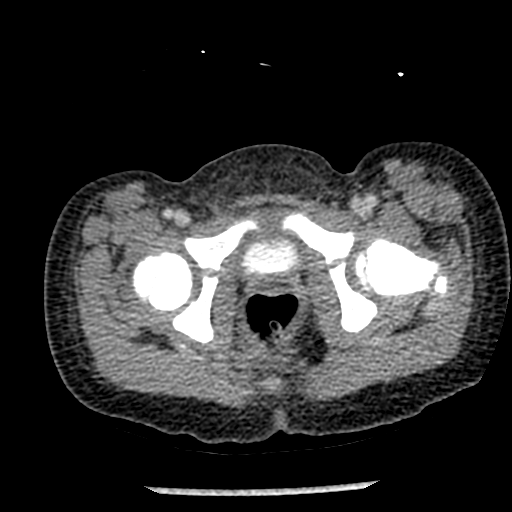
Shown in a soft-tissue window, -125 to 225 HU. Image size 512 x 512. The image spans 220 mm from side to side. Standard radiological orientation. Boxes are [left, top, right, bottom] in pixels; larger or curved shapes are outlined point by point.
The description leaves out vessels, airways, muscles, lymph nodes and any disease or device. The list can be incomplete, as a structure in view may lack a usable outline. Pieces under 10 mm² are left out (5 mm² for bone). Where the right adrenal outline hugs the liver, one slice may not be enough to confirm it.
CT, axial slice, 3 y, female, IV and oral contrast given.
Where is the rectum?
Outline 261,287 293,288 308,299 307,314 295,348 286,363 275,371 267,371 257,363 244,346 237,328 238,300 247,292; 8.6 cm².
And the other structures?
- Right proximal femur: outline 157,251 170,251 180,255 191,271 189,295 181,305 172,309 159,309 152,306 136,292 133,286 133,274 136,264; 5.1 cm²
- Urinary bladder: [240, 232, 299, 278]; 4.4 cm²
- Left proximal femur: outline 376,239 391,241 419,258 435,262 437,268 428,287 423,291 393,295 376,293 364,288 358,278 355,263 358,255; [435, 277, 447, 293]; 6.5 cm²
- Other bones: outline 204,276 209,278 217,278 217,283 209,308 209,322 213,336 209,341 206,342 198,341 190,337 176,329 173,325 173,319 199,297 202,290 202,280; outline 248,220 253,222 255,227 248,228 241,235 237,245 221,261 219,265 220,267 217,270 209,267 201,267 186,248 184,242 187,238 213,237 236,224; outline 296,214 304,216 311,222 329,232 351,232 354,239 347,255 341,258 336,258 330,263 327,263 325,256 321,252 310,247 295,231 283,226 284,221 288,216; outline 342,262 345,264 344,276 347,284 353,291 371,301 375,305 377,311 370,321 356,332 344,329 341,324 341,304 329,271
- Skin surface: outline 399,141 436,142 465,155 489,183 510,229 510,304 487,363 472,384 420,413 390,425 332,436 283,435 251,444 211,444 156,431 93,411 70,392 57,371 46,336 43,277 54,225 65,204 80,188 99,177 125,170 182,177 228,152 258,144 296,146 345,167 379,146